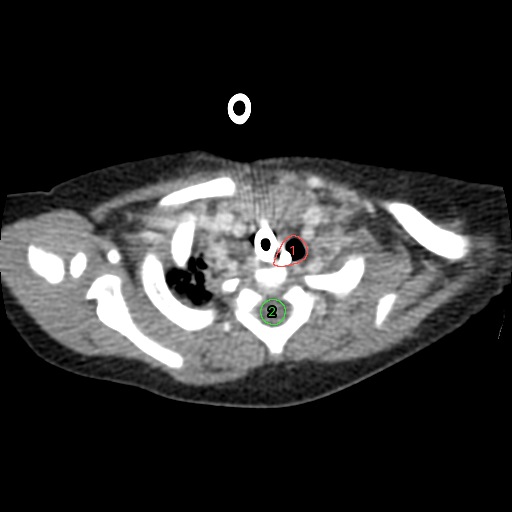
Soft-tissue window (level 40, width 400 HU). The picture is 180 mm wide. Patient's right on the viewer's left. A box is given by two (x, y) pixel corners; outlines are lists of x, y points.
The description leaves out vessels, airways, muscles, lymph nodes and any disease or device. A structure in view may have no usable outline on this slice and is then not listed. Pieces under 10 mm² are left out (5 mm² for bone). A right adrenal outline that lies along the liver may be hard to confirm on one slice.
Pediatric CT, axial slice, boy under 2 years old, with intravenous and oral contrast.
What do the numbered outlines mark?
1: esophagus
2: spinal canal
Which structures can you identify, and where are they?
- Spinal canal: (260, 299)-(285, 324)
- Right lung: (179, 278)-(203, 294)
- Esophagus: (273, 235)-(307, 266)
- Skeleton: (28, 246)-(64, 283); (70, 252)-(86, 277); outline (106, 274) (119, 278) (120, 293) (131, 321) (146, 337) (178, 354) (182, 359) (179, 367) (169, 366) (146, 353) (128, 337) (106, 325) (98, 317) (96, 311) (98, 300) (94, 297) (88, 298) (86, 295) (95, 280); outline (149, 254) (155, 256) (161, 264) (165, 284) (173, 297) (188, 308) (202, 311) (210, 310) (212, 312) (210, 323) (199, 329) (187, 330) (173, 322) (160, 311) (147, 294) (142, 278) (142, 267); outline (224, 177) (229, 178) (234, 184) (234, 191) (231, 195) (196, 198) (178, 204) (162, 205) (160, 203) (163, 198) (175, 191) (192, 185); (171, 214)-(195, 265); (222, 278)-(238, 291); outline (244, 288) (250, 289) (261, 296) (261, 299) (252, 308) (250, 313) (263, 325) (271, 328) (284, 324) (292, 314) (294, 308) (284, 298) (284, 295) (288, 291) (300, 288) (315, 298) (306, 321) (292, 333) (278, 353) (272, 352) (264, 341) (236, 317) (236, 299); (256, 266)-(285, 286); outline (359, 257) (362, 258) (363, 261) (363, 272) (356, 285) (347, 293) (339, 295) (326, 289) (311, 287) (308, 284) (308, 281) (306, 279) (308, 277) (313, 275) (331, 274) (337, 272) (351, 258); (307, 176)-(325, 188); (376, 294)-(395, 325); outline (394, 203) (410, 206) (439, 228) (460, 236) (465, 242) (463, 254) (456, 258) (450, 258) (440, 255) (421, 244) (407, 231) (389, 209) (388, 206)
- Outer skin contour: outline (193, 149) (206, 149) (239, 160) (284, 154) (337, 157) (494, 184) (503, 194) (509, 223) (511, 267) (507, 285) (464, 324) (417, 353) (340, 391) (287, 407) (228, 407) (177, 401) (130, 385) (78, 375) (41, 359) (23, 342) (6, 311) (0, 241) (9, 196) (48, 190) (65, 180) (113, 164)